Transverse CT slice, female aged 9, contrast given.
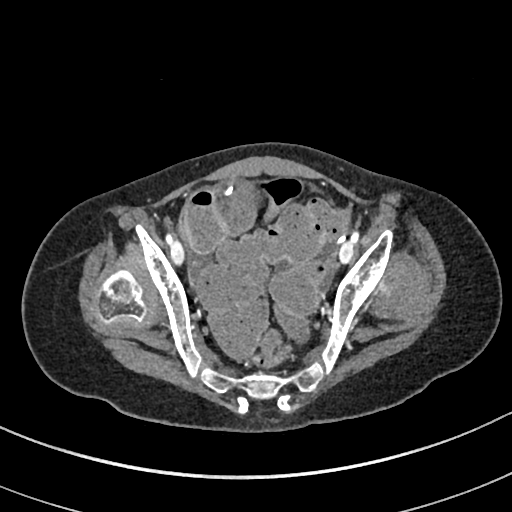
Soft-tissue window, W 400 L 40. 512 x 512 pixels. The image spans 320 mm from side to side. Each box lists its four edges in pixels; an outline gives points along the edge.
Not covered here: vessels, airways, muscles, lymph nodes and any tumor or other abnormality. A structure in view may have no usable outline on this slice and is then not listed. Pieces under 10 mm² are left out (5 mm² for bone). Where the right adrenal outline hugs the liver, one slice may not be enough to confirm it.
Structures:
| Organ or tissue | Where |
|---|---|
| Large intestine | outline (278, 177) (300, 180) (303, 189) (296, 200) (300, 204) (316, 196) (333, 206) (347, 209) (350, 231) (339, 244) (336, 269) (310, 317) (307, 342) (300, 345) (283, 330) (275, 316) (274, 299) (268, 292) (269, 326) (281, 334) (283, 343) (270, 354) (257, 352) (245, 359) (234, 359) (222, 349) (212, 333) (196, 288) (199, 273) (215, 263) (216, 252) (195, 254) (188, 251) (180, 239) (177, 222) (189, 196) (204, 186) (234, 178) (232, 189) (236, 196) (245, 204) (256, 204) (261, 198) (260, 183) |
| Urinary bladder | left=234, top=180, right=258, bottom=202 |
| Rectum | outline (284, 344) (287, 344) (289, 346) (290, 351) (287, 358) (283, 362) (270, 367) (262, 367) (256, 365) (252, 361) (252, 358) (257, 354) (271, 356) |
| Right femoral head | left=95, top=269, right=146, bottom=323 |
| Other bones | outline (137, 225) (145, 230) (161, 250) (182, 285) (188, 306) (189, 322) (192, 326) (193, 345) (200, 357) (194, 376) (189, 372) (176, 347) (165, 304) (145, 263) (143, 248) (136, 231); outline (316, 363) (321, 368) (321, 378) (315, 387) (308, 391) (303, 391) (295, 384) (287, 382) (282, 384) (273, 395) (266, 397) (251, 395) (240, 385) (217, 390) (210, 387) (201, 379) (202, 372) (207, 368) (223, 378) (242, 379) (247, 376) (265, 375) (287, 379) (297, 375) (304, 369) (308, 369); left=238, top=397, right=247, bottom=413; left=278, top=395, right=289, bottom=410; outline (386, 230) (391, 232) (391, 243) (383, 273) (355, 312) (339, 352) (327, 373) (322, 354) (330, 337) (331, 318) (333, 317) (338, 286) (363, 254) |
| Outer skin contour | outline (260, 142) (315, 148) (368, 170) (427, 188) (457, 206) (485, 239) (501, 281) (499, 321) (482, 351) (460, 369) (437, 379) (395, 407) (363, 419) (314, 425) (278, 435) (227, 435) (149, 423) (128, 417) (101, 401) (75, 395) (55, 383) (35, 360) (24, 334) (21, 316) (22, 293) (30, 264) (52, 227) (68, 211) (93, 196) (184, 160) |